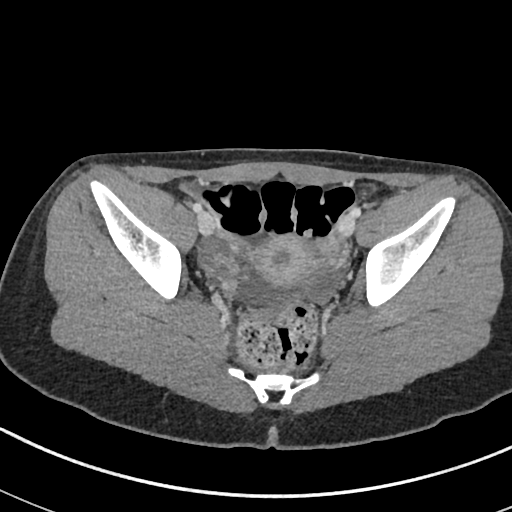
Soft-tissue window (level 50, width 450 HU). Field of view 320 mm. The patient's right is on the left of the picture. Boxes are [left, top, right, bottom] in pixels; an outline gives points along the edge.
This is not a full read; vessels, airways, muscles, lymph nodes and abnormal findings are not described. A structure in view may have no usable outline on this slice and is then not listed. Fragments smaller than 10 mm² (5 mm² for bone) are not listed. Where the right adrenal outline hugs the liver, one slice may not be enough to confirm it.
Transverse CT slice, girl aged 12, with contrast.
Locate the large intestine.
Outline 268,180 308,185 350,185 356,191 357,201 341,215 329,235 310,240 282,233 246,243 218,231 214,216 198,196 202,189 214,184.
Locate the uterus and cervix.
Outline 288,235 301,238 312,246 318,258 318,266 315,272 299,285 288,289 276,289 264,282 258,275 252,264 251,254 254,248 264,240.
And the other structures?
Rectum: outline 297,300 313,306 319,316 317,342 309,368 303,373 286,374 258,372 243,366 234,351 235,330 240,313 249,308 280,306
Gonads (ovaries): outline 209,237 218,237 225,240 229,245 228,254 224,257 217,258 204,256 200,252 200,246 202,242; outline 329,236 338,236 342,242 343,250 341,255 337,259 332,261 324,261 320,258 318,254 317,245 322,239
Bones: outline 93,181 103,184 139,220 175,246 180,255 181,271 177,291 172,298 165,298 156,291 118,249 94,197 90,185; outline 230,368 240,370 243,373 243,376 247,380 251,381 254,381 259,375 266,374 286,375 294,379 302,380 305,380 314,374 317,374 318,379 316,382 294,393 289,403 287,404 283,404 280,402 285,394 284,389 276,392 267,390 265,388 264,391 268,397 266,401 262,402 259,400 253,388 245,380 232,375 228,371; outline 447,197 454,199 453,210 428,257 389,299 377,306 371,305 366,295 366,260 370,250 381,241 413,225
Skin surface: outline 208,148 342,150 451,164 480,176 511,210 510,395 422,433 360,447 295,452 251,447 216,450 169,443 110,425 43,395 1,365 1,267 26,218 55,180 71,164 94,154